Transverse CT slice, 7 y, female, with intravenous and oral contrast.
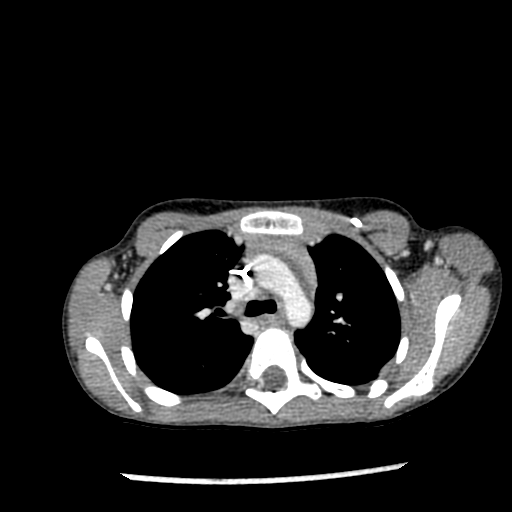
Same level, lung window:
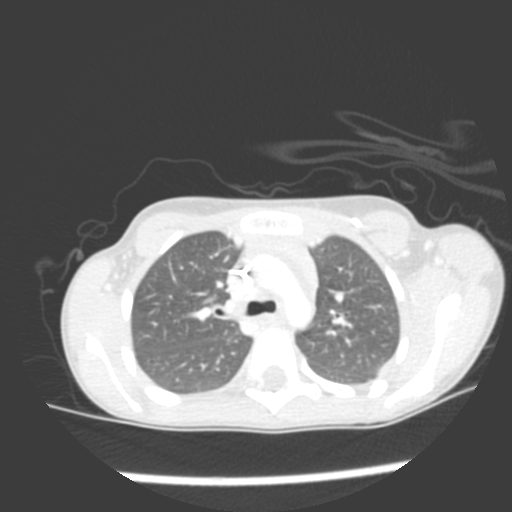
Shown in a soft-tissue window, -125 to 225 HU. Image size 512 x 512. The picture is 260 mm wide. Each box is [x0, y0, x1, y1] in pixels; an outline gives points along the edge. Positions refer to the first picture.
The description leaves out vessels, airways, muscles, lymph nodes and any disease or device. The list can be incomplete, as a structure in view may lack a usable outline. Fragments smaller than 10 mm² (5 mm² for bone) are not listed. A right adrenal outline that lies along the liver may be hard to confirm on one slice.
Anatomy:
Spinal canal: [262, 367, 286, 388]
Right lung: outline 205,229 221,230 243,247 238,262 229,271 227,284 230,296 225,308 238,317 241,328 251,336 253,343 239,371 223,387 182,395 156,385 139,368 132,350 129,321 134,290 150,264 183,236
Left lung: outline 331,236 350,240 377,265 391,289 399,319 399,337 392,355 376,369 373,377 357,383 343,383 320,375 309,365 296,343 296,334 311,324 316,313 318,272 311,250 with a hole 332,289 344,292 342,301 335,300 with a hole 331,309 337,315 342,313 352,326 333,324 329,313
Thymus: outline 269,237 288,238 300,243 306,248 313,264 315,277 314,285 307,283 295,268 276,251 261,251 247,256 248,246 253,240
Esophagus: [258, 314, 284, 326]
Skeleton: outline 89,337 94,337 100,343 121,387 126,394 139,406 139,411 136,411 131,407 117,388 111,378 104,361 98,355 89,351 86,348 85,342; [121, 290, 132, 320]; [121, 347, 135, 374]; [145, 386, 179, 406]; [160, 231, 182, 253]; [241, 211, 302, 235]; outline 270,328 281,330 287,334 293,350 299,381 303,384 315,384 320,391 320,395 316,399 305,394 296,395 275,413 246,393 248,389 275,393 288,387 285,370 277,364 266,367 257,378 253,378 249,371 258,336; outline 303,360 314,374 329,382 350,387 353,390 353,395 350,397 340,397 333,392 323,388 320,384 302,370 301,363; [369, 379, 387, 397]; outline 454,294 457,294 460,297 460,303 447,324 446,333 433,370 431,388 421,395 403,397 387,407 384,404 386,399 410,381 428,360 435,343 435,315 437,307 443,299; [386, 268, 403, 300]; [396, 337, 408, 363]
Outer skin contour: outline 353,196 394,202 426,226 458,226 471,230 488,244 499,263 502,276 500,302 481,349 460,379 426,407 393,421 329,428 293,431 224,427 166,429 116,416 100,407 81,387 68,361 62,334 66,295 81,267 115,243 143,211 160,202 179,198 303,200